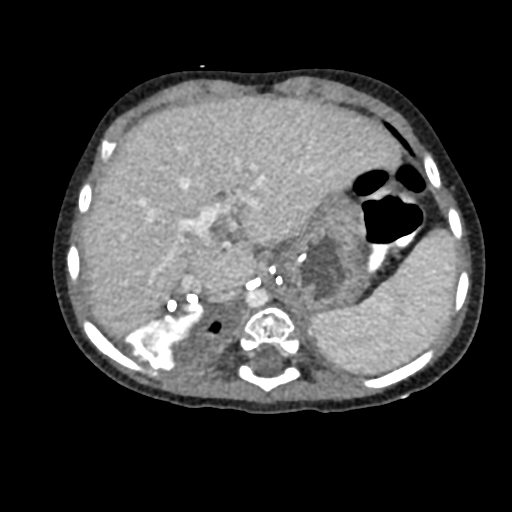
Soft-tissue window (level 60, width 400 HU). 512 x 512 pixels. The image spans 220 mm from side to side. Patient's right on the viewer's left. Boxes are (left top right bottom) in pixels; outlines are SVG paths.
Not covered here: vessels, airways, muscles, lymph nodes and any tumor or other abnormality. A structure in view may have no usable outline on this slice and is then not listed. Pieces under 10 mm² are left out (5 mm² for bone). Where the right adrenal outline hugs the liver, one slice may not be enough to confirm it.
Axial CT, boy, 3 years old, contrast given.
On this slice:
The spinal canal is at (253 346 285 376). Left lung at (386 124 402 142). Liver: outline M258 95L305 98L359 112L395 138L399 158L392 165H374L359 172L285 239L256 245L255 273L232 297H211L203 290L197 277L186 271L159 312L132 331L122 335L110 333L95 318L84 299L81 238L96 183L115 151L135 125L160 109L201 99Z. Spleen at outline M436 228L447 230L458 247L454 298L439 335L412 359L381 372L353 373L330 362L316 344L311 328L312 315L365 301L402 264L418 242Z. Stomach: outline M335 197L347 198L357 207L363 264L346 305L307 312L297 304L278 272L276 255L328 200Z. The large intestine is at outline M402 160L414 165L425 179L426 188L419 200L426 210V220L407 245L394 247L389 252L384 266L376 274L366 276V247L361 233L360 212L352 196L351 185L365 170L392 166Z. Right kidney at (142 322 169 353). Bones: (68 246 79 278); (79 185 91 211); outline M86 322L93 325L120 353L134 362L140 369H132L125 366L101 351L86 333L84 328V324Z; (102 141 115 157); outline M242 366H247L252 373L259 378L277 377L283 374L288 368H294L299 373V375L294 379L285 383L278 384L267 391L259 385L241 377L239 370Z; (241 308 298 353); outline M428 352H431V356L428 361L419 369L404 378L381 387H371L365 384L366 381L380 378L394 370L411 363Z; (425 157 439 186); (448 209 461 237); (456 273 468 309). The skin surface is at outline M306 68L356 72L391 86L419 110L446 150L471 198L484 245L482 306L467 349L445 374L423 389L395 401L347 411L262 414L187 407L143 395L113 380L86 357L72 338L58 304L52 271L53 240L62 200L76 164L97 125L124 94L164 74L195 69L268 72Z.